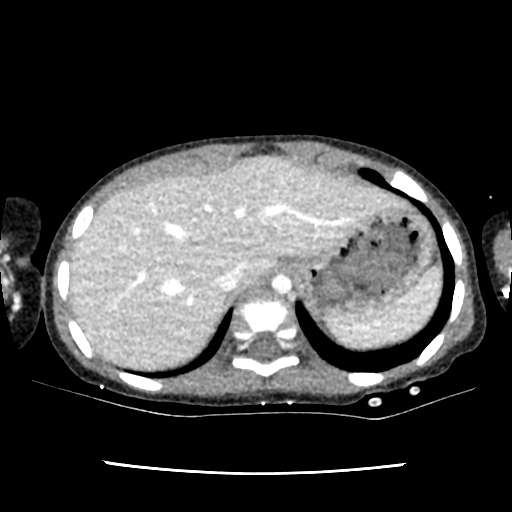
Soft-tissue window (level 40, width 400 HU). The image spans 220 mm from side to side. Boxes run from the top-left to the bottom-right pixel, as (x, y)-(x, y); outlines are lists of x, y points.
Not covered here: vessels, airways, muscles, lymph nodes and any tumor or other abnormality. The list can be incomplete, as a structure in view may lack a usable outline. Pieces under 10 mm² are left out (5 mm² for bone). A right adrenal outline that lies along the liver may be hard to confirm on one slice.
Axial CT, boy, younger than 2 years, contrast-enhanced.
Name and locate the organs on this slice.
[{"structure": "liver", "location": ["outline (254, 156) (310, 160) (388, 192) (402, 199) (405, 205) (361, 221) (323, 253) (280, 256) (266, 275) (235, 291) (198, 352) (181, 363) (147, 370) (121, 365) (98, 355) (72, 311) (69, 272) (74, 247) (100, 205) (118, 190) (152, 176) (208, 170)"]},
{"structure": "right lung", "location": ["outline (228, 313) (230, 314) (229, 323) (219, 347) (215, 353) (202, 364) (196, 367) (183, 370) (183, 368) (192, 362) (208, 345) (222, 320)"]},
{"structure": "spinal canal", "location": ["(247, 332)-(282, 364)"]},
{"structure": "esophagus", "location": ["(276, 255)-(308, 274)"]},
{"structure": "stomach", "location": ["outline (399, 208) (414, 210) (429, 223) (435, 239) (435, 252) (429, 266) (405, 290) (380, 307) (327, 316) (314, 315) (298, 290) (294, 277) (308, 267) (311, 257) (329, 252) (359, 224) (382, 212)"]},
{"structure": "left lung", "location": ["outline (419, 206) (437, 223) (453, 261) (453, 294) (447, 320) (416, 357) (389, 369) (351, 371) (329, 363) (316, 352) (304, 334) (296, 315) (298, 303) (332, 341) (358, 352) (401, 344) (417, 334) (434, 314) (442, 294) (443, 265) (434, 228)", "(360, 169)-(392, 189)"]},
{"structure": "spleen", "location": ["outline (436, 264) (441, 265) (441, 285) (437, 303) (426, 322) (408, 337) (383, 346) (355, 349) (337, 339) (324, 324) (323, 319) (327, 317) (367, 312) (387, 305)"]},
{"structure": "bones", "location": ["(58, 262)-(68, 296)", "(69, 322)-(91, 355)", "(72, 207)-(92, 237)", "(121, 373)-(159, 389)", "outline (291, 356) (297, 360) (293, 365) (282, 367) (268, 375) (262, 375) (250, 369) (237, 367) (234, 364) (234, 361) (237, 358) (246, 358) (262, 364) (268, 364) (280, 358)", "(238, 333)-(249, 338)", "(242, 302)-(286, 331)", "(279, 329)-(294, 337)", "(350, 373)-(381, 385)", "(392, 172)-(425, 200)", "(418, 336)-(443, 363)", "(443, 224)-(461, 262)", "(452, 282)-(463, 317)"]},
{"structure": "skin surface", "location": ["outline (250, 134) (313, 134) (362, 144) (414, 168) (445, 197) (469, 226) (478, 228) (498, 218) (510, 220) (510, 295) (492, 302) (478, 342) (437, 376) (424, 377) (396, 391) (379, 391) (352, 405) (190, 407) (132, 399) (91, 385) (64, 362) (47, 339) (40, 335) (24, 337) (15, 331) (1, 306) (4, 302) (0, 282) (1, 210) (11, 202) (23, 200) (33, 205) (43, 220) (52, 226) (103, 176) (139, 156) (192, 140)"]}]